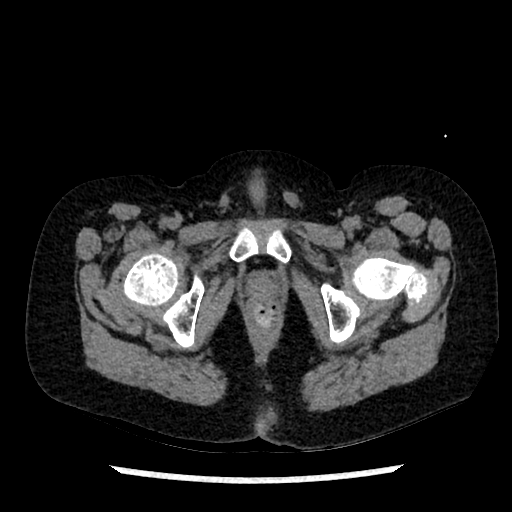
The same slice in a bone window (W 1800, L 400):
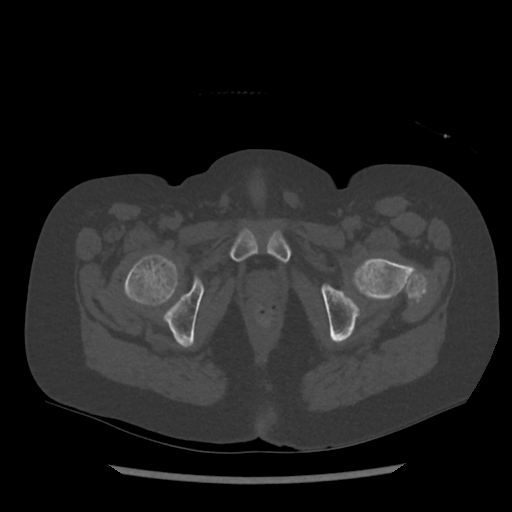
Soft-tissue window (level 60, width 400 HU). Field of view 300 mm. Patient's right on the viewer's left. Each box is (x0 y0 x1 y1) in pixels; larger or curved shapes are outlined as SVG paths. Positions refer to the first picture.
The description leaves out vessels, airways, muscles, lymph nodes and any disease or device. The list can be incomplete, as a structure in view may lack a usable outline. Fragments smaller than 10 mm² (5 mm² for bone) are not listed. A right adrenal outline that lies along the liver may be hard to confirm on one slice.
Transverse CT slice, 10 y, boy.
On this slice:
[{"structure": "upper right femur", "location": ["(124 254 177 304)"], "area": "area 7.3 cm²"},
{"structure": "prostate gland", "location": ["(245 275 280 296)"], "area": "area 2.3 cm²"},
{"structure": "rectum", "location": ["(248 297 278 338)"], "area": "area 3.3 cm²"},
{"structure": "gonad", "location": ["(282 191 299 207)"]},
{"structure": "upper left femur", "location": ["(352 258 426 302)"], "area": "area 8.2 cm²"},
{"structure": "remaining bones", "location": ["outline M196 278L200 281L203 287V294L195 317L193 342L188 346H183L175 339L164 319V315L182 295L191 289Z", "(230 229 257 260)", "(267 231 290 261)", "(322 284 359 341)"]},
{"structure": "body surface (skin)", "location": ["outline M245 150H272L293 155L341 184L372 166H420L447 176L469 196L483 219L493 247L499 322L485 367L464 400L367 441L305 451L258 440L218 444L175 439L70 407L41 388L26 354V304L38 240L55 205L73 188L90 180L143 174L178 183L204 171L225 156Z"]}]